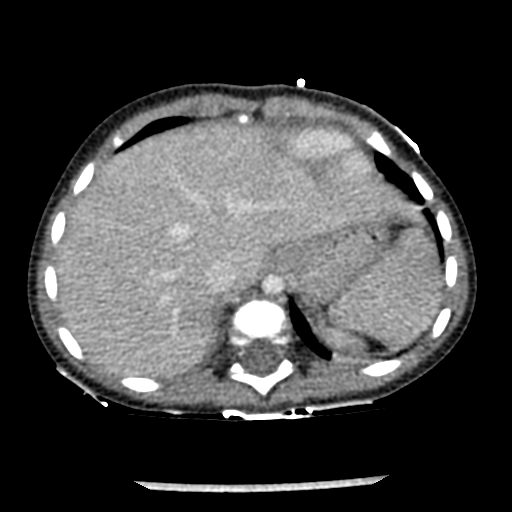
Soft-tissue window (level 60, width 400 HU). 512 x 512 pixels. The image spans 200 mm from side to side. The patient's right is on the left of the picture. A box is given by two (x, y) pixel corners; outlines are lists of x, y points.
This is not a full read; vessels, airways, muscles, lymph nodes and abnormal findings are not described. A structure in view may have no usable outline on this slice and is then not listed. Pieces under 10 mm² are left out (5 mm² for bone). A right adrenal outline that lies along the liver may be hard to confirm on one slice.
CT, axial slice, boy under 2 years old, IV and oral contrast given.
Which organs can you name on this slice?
Vertebral canal, right lung, left lung, heart, esophagus, liver, spleen, stomach, small bowel and left kidney.
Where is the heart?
Outline (296, 122) (325, 122) (337, 126) (356, 142) (379, 174) (372, 176) (326, 172) (309, 167) (271, 127) (274, 124).
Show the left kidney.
At (319, 327)-(367, 354).
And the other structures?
- Vertebral canal: (241, 338)-(279, 376)
- Right lung: (134, 118)-(183, 140)
- Left lung: (291, 306)-(316, 346); outline (379, 154) (390, 160) (412, 181) (420, 197) (418, 200) (411, 197) (394, 182) (391, 181) (379, 169) (376, 163) (376, 157)
- Esophagus: (265, 249)-(285, 265)
- Liver: outline (218, 121) (265, 126) (304, 166) (315, 172) (381, 180) (400, 194) (409, 206) (409, 213) (396, 219) (377, 218) (349, 223) (273, 247) (263, 259) (268, 267) (264, 277) (241, 291) (236, 291) (238, 274) (234, 267) (224, 259) (213, 259) (205, 269) (205, 276) (214, 291) (214, 329) (204, 358) (187, 371) (167, 379) (107, 375) (88, 360) (60, 313) (56, 259) (70, 209) (96, 172) (118, 154) (178, 128)
- Spleen: outline (412, 226) (421, 228) (432, 239) (441, 263) (437, 307) (426, 328) (410, 342) (396, 346) (334, 320) (328, 313) (331, 301) (371, 269) (393, 248) (402, 231)
- Stomach: outline (375, 220) (387, 222) (390, 244) (384, 253) (374, 259) (333, 267) (309, 276) (297, 275) (283, 265) (286, 260) (286, 248) (296, 242) (351, 224)
- Small bowel: outline (353, 265) (358, 266) (360, 275) (343, 287) (328, 303) (323, 303) (316, 299) (310, 293) (301, 279) (303, 277) (314, 276) (334, 268)
- Bone: (44, 266)-(57, 299); (51, 212)-(65, 243); (58, 327)-(82, 358); (74, 163)-(93, 193); (122, 377)-(158, 392); outline (284, 360) (287, 360) (292, 365) (291, 372) (273, 384) (264, 394) (262, 394) (249, 383) (239, 381) (232, 377) (233, 372) (231, 371) (231, 368) (236, 363) (242, 368) (245, 373) (262, 378) (274, 373); (233, 338)-(247, 344); (234, 300)-(284, 337); (363, 360)-(400, 376); (367, 132)-(389, 154); (412, 172)-(432, 199); (433, 308)-(450, 337); (437, 211)-(451, 241); (445, 256)-(457, 286)
- Body surface (skin): outline (194, 83) (285, 84) (338, 94) (380, 114) (425, 160) (461, 214) (471, 241) (477, 277) (469, 322) (452, 349) (436, 365) (400, 389) (368, 403) (309, 406) (288, 413) (246, 413) (230, 408) (219, 413) (183, 417) (98, 400) (57, 368) (36, 332) (27, 296) (30, 253) (46, 204) (75, 152) (105, 118) (152, 92)